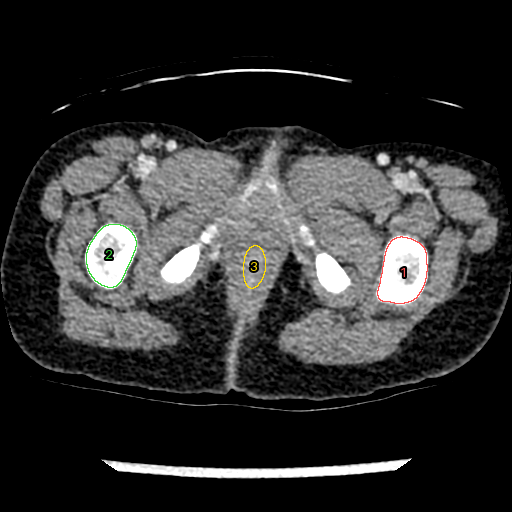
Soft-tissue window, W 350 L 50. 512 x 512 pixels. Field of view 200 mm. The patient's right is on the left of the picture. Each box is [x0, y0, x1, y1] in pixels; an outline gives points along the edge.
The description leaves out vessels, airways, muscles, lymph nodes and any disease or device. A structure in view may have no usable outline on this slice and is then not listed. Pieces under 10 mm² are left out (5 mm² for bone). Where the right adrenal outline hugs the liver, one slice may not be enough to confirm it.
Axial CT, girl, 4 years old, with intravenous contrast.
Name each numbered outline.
1: left proximal femur
2: right proximal femur
3: rectum
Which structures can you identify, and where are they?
- Rectum: [243, 245, 265, 288]; 1.2 cm²
- Right proximal femur: [86, 224, 136, 287]; 3.7 cm²
- Left proximal femur: outline 400,236 411,238 424,247 427,264 425,282 417,297 411,301 404,303 382,301 378,298 377,290 385,251 390,241; 4.1 cm²
- Other bones: [161, 244, 199, 283]; [315, 253, 350, 293]
- Skin surface: outline 114,121 170,124 194,132 206,142 244,127 298,126 319,132 345,149 364,144 408,141 442,146 474,156 493,170 510,205 506,209 511,240 510,304 485,344 456,370 434,379 340,400 269,401 240,395 169,394 107,384 47,369 19,345 1,307 4,302 0,272 4,243 1,243 1,237 8,227 24,183 42,154 71,132